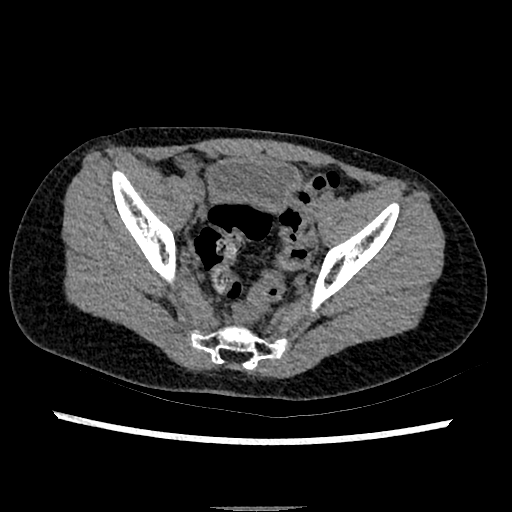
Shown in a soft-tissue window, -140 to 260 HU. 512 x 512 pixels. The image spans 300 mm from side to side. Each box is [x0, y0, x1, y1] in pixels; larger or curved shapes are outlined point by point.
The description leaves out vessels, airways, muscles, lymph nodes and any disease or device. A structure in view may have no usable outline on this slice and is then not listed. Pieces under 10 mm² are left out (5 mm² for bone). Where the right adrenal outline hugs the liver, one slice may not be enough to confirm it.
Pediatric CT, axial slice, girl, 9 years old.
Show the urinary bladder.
Outline 235,157 277,160 294,167 301,178 286,203 276,210 266,210 241,201 215,201 209,190 208,171 214,163; 13.4 cm².
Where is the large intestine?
At [174, 153, 202, 171]; outline 332,170 338,173 340,184 336,189 321,192 311,204 304,237 308,254 298,269 283,276 285,288 282,295 270,302 254,285 263,269 274,266 272,259 282,249 277,221 264,239 246,241 237,251 230,268 241,281 241,294 229,299 215,290 193,248 194,235 208,221 207,211 218,204 238,203 274,213 287,205 308,172; 29.5 cm².
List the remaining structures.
Rectum: [232, 288, 269, 323]; 3.0 cm²
Bones: outline 116,171 125,176 142,201 171,231 175,246 175,267 171,280 166,279 152,267 125,226 117,209 112,186 112,175; outline 232,327 245,329 261,340 267,338 272,344 277,340 284,339 286,341 285,348 279,357 259,359 253,368 248,369 244,367 243,364 254,356 255,354 253,351 236,351 219,347 216,353 223,361 217,363 212,360 209,352 203,349 197,349 192,344 192,334 194,333 200,335 203,333 210,334 217,330 223,331 226,328; outline 392,203 397,204 399,210 385,243 337,291 313,310 312,298 315,284 327,253 361,231
Skin surface: outline 146,126 222,126 299,134 366,150 412,168 455,206 473,234 487,280 485,306 477,325 454,351 407,375 355,393 310,401 158,391 116,379 40,349 19,327 9,297 10,258 24,212 47,174 77,147 99,136